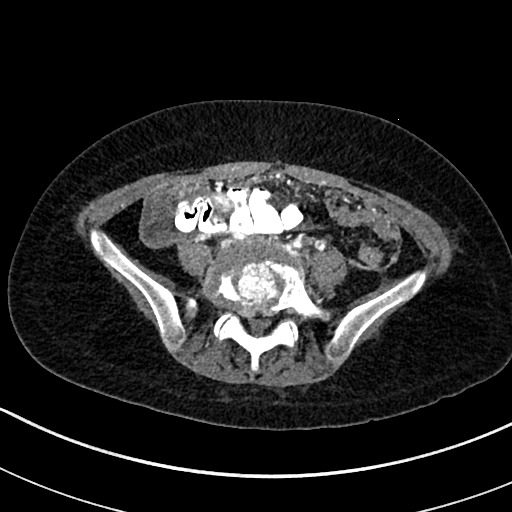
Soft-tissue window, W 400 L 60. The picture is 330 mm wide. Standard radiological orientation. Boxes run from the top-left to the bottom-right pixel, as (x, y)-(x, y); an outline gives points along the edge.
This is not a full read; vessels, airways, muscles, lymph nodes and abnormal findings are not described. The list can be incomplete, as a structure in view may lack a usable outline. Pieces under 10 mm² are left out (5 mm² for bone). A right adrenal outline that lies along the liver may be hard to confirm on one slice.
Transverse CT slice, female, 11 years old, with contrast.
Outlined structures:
[{"structure": "small intestine", "location": ["outline (233, 186) (267, 189) (271, 194) (267, 201) (269, 204) (279, 212) (288, 204) (295, 204) (303, 215) (303, 221) (310, 220) (313, 227) (309, 230) (246, 235) (230, 230) (208, 233) (197, 227) (185, 233) (174, 226) (174, 213) (179, 202) (201, 194) (224, 192)"], "area": "20.2 cm²"},
{"structure": "large intestine", "location": ["(358, 244)-(382, 266)"], "area": "1.7 cm²"},
{"structure": "bones", "location": ["outline (94, 232) (104, 234) (122, 255) (171, 294) (177, 309) (179, 322) (184, 331) (184, 337) (176, 348) (169, 349) (164, 344) (156, 315) (142, 291) (106, 261) (96, 250) (92, 242) (92, 234)", "(186, 300)-(197, 317)", "outline (226, 314) (234, 316) (242, 329) (248, 335) (255, 338) (262, 338) (271, 335) (279, 325) (284, 322) (292, 322) (295, 325) (297, 329) (297, 337) (291, 345) (278, 343) (263, 351) (258, 356) (257, 366) (254, 368) (252, 366) (252, 356) (243, 346) (231, 337) (221, 338) (214, 332) (214, 327) (217, 321)", "outline (267, 262) (294, 269) (303, 283) (307, 296) (318, 312) (305, 315) (292, 307) (275, 310) (273, 308) (280, 300) (286, 281) (269, 266) (267, 268) (270, 274) (269, 279) (275, 291) (275, 294) (271, 297) (264, 295) (257, 300) (241, 295) (233, 300) (225, 297) (219, 290) (222, 278) (228, 277) (238, 294) (240, 292) (239, 281) (243, 275) (244, 268) (248, 265) (253, 265) (253, 268) (257, 271) (259, 265)", "outline (416, 272) (423, 273) (424, 278) (418, 289) (410, 297) (390, 307) (374, 319) (341, 357) (330, 361) (325, 359) (323, 354) (324, 347) (335, 336) (340, 323) (349, 312) (380, 296)"]},
{"structure": "skin surface", "location": ["outline (207, 100) (287, 100) (365, 112) (404, 128) (445, 157) (482, 198) (510, 244) (510, 364) (459, 395) (402, 417) (345, 429) (289, 431) (220, 427) (173, 417) (83, 389) (43, 368) (20, 341) (8, 307) (10, 265) (36, 203) (66, 166) (106, 134) (158, 110)"]}]